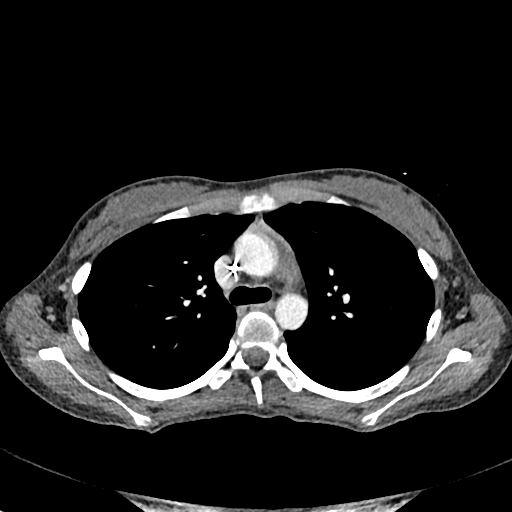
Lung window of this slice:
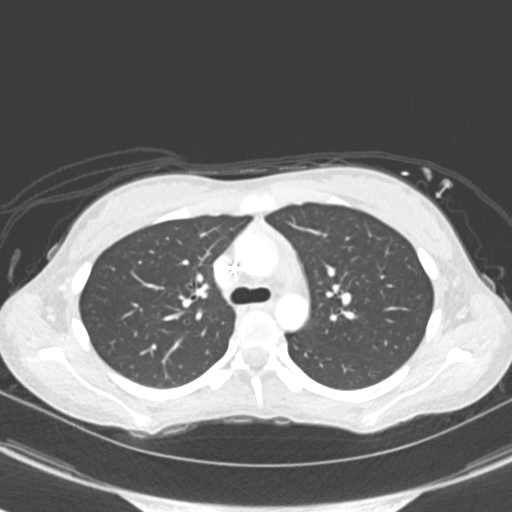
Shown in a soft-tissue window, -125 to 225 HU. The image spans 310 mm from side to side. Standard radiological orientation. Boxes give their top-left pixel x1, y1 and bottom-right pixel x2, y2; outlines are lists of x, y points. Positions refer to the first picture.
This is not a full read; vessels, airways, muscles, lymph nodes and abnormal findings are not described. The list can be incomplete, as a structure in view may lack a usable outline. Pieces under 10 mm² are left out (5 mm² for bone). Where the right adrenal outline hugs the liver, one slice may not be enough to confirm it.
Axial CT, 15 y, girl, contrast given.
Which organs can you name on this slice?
Right breast, right lung, spinal canal, thymus, esophagus, left lung and left breast.
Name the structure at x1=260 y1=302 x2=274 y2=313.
Esophagus.
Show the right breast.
Outline [162, 182, 196, 183, 206, 185, 208, 189, 202, 193, 131, 211, 104, 226, 79, 247, 76, 245, 76, 241, 86, 222, 110, 198, 127, 190].
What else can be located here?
- Right lung: outline [205, 214, 251, 217, 245, 228, 213, 262, 213, 279, 235, 311, 227, 348, 208, 369, 182, 385, 149, 387, 137, 383, 107, 365, 94, 350, 78, 310, 80, 293, 94, 261, 117, 240, 151, 224] with a hole [204, 283, 208, 285, 208, 295, 202, 298, 194, 292] with a hole [181, 295, 192, 301, 187, 308, 181, 305]
- Spinal canal: outline [250, 348, 260, 349, 264, 351, 266, 354, 265, 361, 258, 367, 253, 367, 249, 365, 244, 358, 246, 350]
- Thymus: outline [258, 218, 261, 218, 268, 227, 276, 232, 286, 242, 291, 251, 289, 251, 275, 236, 254, 228, 252, 226, 252, 223]
- Left lung: outline [304, 202, 348, 206, 384, 222, 411, 243, 431, 281, 433, 308, 421, 342, 398, 369, 372, 385, 359, 389, 335, 389, 323, 385, 309, 377, 288, 354, 284, 335, 304, 324, 310, 299, 296, 252, 278, 230, 278, 210] with a hole [346, 292, 350, 301, 343, 304, 341, 295]
- Left breast: outline [335, 174, 356, 174, 390, 180, 413, 192, 428, 205, 447, 236, 451, 244, 453, 258, 451, 260, 447, 258, 428, 235, 388, 204, 374, 197, 331, 184, 328, 178]
- Bones: outline [50, 347, 58, 347, 62, 351, 66, 361, 85, 382, 103, 392, 112, 395, 126, 407, 138, 414, 148, 417, 149, 420, 144, 420, 144, 424, 136, 423, 132, 415, 121, 404, 109, 397, 99, 394, 84, 385, 61, 362, 57, 360, 42, 359, 39, 356, 39, 351, 41, 349]; outline [86, 263, 90, 265, 89, 273, 80, 290, 75, 293, 72, 289, 72, 280, 77, 271]; outline [73, 319, 76, 319, 81, 323, 87, 334, 87, 349, 81, 346, 74, 334, 72, 327]; outline [231, 340, 234, 342, 237, 341, 238, 343, 236, 344, 233, 354, 220, 367, 221, 370, 230, 372, 230, 375, 220, 386, 215, 389, 207, 383, 185, 395, 157, 401, 142, 398, 130, 393, 118, 385, 110, 375, 114, 374, 140, 386, 155, 390, 170, 390, 178, 388, 196, 380, 218, 362, 226, 354]; x1=157 y1=208 x2=187 y2=221; x1=231 y1=352 x2=247 y2=369; outline [258, 311, 267, 315, 275, 323, 278, 330, 278, 335, 276, 339, 274, 340, 272, 338, 273, 330, 270, 325, 264, 320, 259, 320, 255, 318, 248, 322, 241, 336, 238, 334, 238, 328, 243, 318, 250, 312]; outline [250, 341, 271, 342, 277, 349, 283, 343, 291, 361, 306, 376, 326, 388, 341, 392, 362, 390, 386, 380, 406, 366, 408, 370, 397, 385, 381, 395, 361, 402, 338, 400, 316, 393, 305, 387, 302, 387, 299, 391, 293, 391, 280, 378, 275, 369, 265, 369, 264, 367, 270, 355, 266, 349, 257, 344, 249, 347, 242, 346, 245, 342]; outline [265, 195, 272, 199, 271, 208, 264, 208, 260, 210, 245, 212, 244, 211, 243, 202, 246, 197, 254, 196, 254, 199, 259, 203]; x1=252 y1=377 x2=262 y2=403; x1=329 y1=197 x2=345 y2=205; outline [453, 348, 458, 348, 463, 351, 467, 351, 470, 353, 471, 357, 468, 361, 456, 361, 448, 364, 424, 387, 400, 398, 387, 407, 372, 424, 369, 423, 371, 420, 370, 418, 364, 421, 362, 420, 365, 416, 384, 407, 399, 395, 417, 388, 428, 381, 441, 367, 446, 360, 450, 350]; outline [420, 249, 423, 250, 431, 258, 436, 267, 437, 275, 434, 278, 428, 274, 420, 260, 418, 255, 418, 251]; outline [436, 310, 440, 311, 439, 324, 434, 335, 428, 340, 428, 323, 431, 316]
- Skin surface: outline [322, 168, 370, 170, 390, 176, 416, 191, 448, 223, 483, 283, 510, 308, 510, 367, 478, 398, 455, 409, 416, 415, 374, 431, 355, 431, 279, 417, 237, 415, 144, 432, 87, 421, 54, 407, 25, 385, 1, 360, 1, 305, 42, 272, 79, 218, 109, 193, 157, 176, 189, 175, 219, 181, 241, 181]